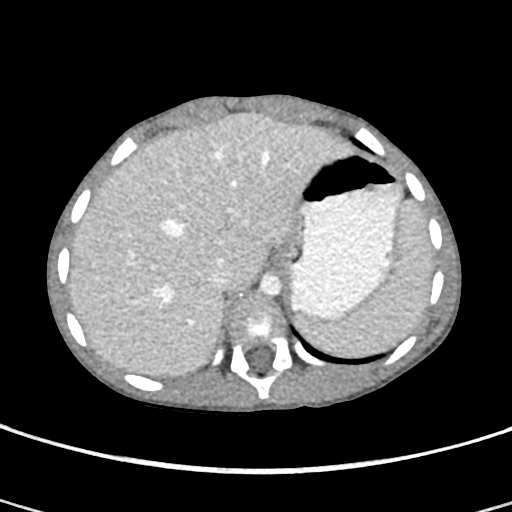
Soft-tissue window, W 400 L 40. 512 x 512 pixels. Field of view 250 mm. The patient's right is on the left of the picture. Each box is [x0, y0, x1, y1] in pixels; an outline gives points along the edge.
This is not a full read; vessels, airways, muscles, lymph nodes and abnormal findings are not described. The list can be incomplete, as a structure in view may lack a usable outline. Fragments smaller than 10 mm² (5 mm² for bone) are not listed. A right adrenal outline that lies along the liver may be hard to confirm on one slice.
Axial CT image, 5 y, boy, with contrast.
Structures:
Spinal canal at [245, 341, 274, 371]. Left lung: [306, 346, 324, 357]. Esophagus: [270, 248, 283, 268]. Liver at outline 237,112 254,112 320,126 357,148 325,161 305,179 291,223 282,240 269,253 256,279 250,285 232,288 226,293 217,343 204,365 178,376 149,376 120,369 91,347 72,305 68,271 76,230 102,181 148,141 167,132; 106.8 cm². The spleen is at outline 407,199 416,200 425,209 429,238 436,250 430,301 424,315 407,336 382,352 364,357 344,357 321,351 297,330 293,317 334,323 350,316 371,300 394,272 400,204; 20.5 cm². Stomach: outline 356,150 387,162 399,172 403,181 403,196 397,214 394,267 384,284 361,307 335,321 318,321 291,312 280,245 292,225 300,190 307,178 330,160; 37.6 cm². The bones are at [58, 249, 69, 281]; [67, 314, 85, 345]; [71, 190, 89, 221]; [112, 138, 135, 163]; [126, 375, 161, 390]; [214, 351, 221, 363]; outline 236,346 239,346 241,348 243,357 247,363 248,367 245,373 248,377 263,379 269,376 274,376 274,379 269,386 266,397 260,397 257,389 250,382 232,370 232,357 234,348; [248, 318, 269, 335]; [272, 338, 291, 371]; [296, 343, 321, 365]; [356, 128, 383, 154]; [387, 337, 415, 363]; [406, 174, 424, 200]; [429, 220, 441, 247]; [431, 272, 443, 303]. Skin surface: outline 260,94 297,96 354,114 386,136 423,173 445,211 459,252 461,293 451,328 424,359 392,381 360,397 325,407 215,411 124,397 97,379 74,356 52,314 46,285 46,264 58,219 94,163 135,124 196,98 253,97.